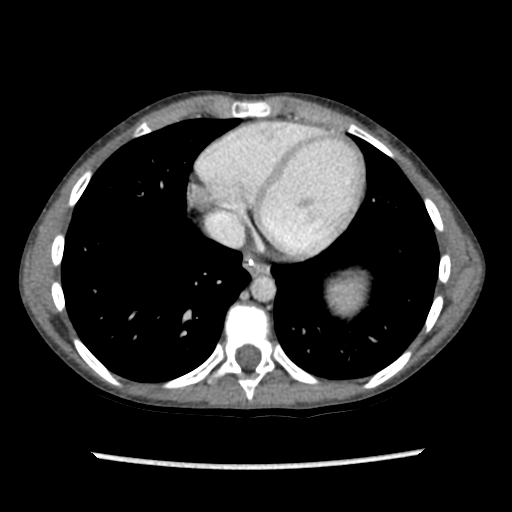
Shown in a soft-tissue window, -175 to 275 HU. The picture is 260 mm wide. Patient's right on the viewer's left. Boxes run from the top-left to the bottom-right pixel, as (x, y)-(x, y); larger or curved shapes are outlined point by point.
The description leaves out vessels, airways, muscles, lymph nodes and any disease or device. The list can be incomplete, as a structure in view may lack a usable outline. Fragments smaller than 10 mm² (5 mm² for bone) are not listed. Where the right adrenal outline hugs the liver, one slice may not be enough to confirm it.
Transverse CT slice, girl aged 9, with intravenous and oral contrast.
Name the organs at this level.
Right lung, heart, spinal canal, esophagus, left lung and spleen.
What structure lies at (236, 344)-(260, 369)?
Spinal canal.
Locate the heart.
Outline (257, 120) (295, 121) (333, 130) (350, 138) (363, 158) (365, 189) (359, 206) (341, 233) (310, 257) (280, 262) (247, 249) (230, 247) (208, 236) (187, 212) (187, 185) (200, 153) (222, 134).
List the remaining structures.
Right lung: outline (196, 118) (236, 118) (239, 121) (206, 145) (193, 161) (185, 189) (186, 215) (207, 238) (239, 252) (241, 266) (250, 278) (227, 309) (219, 338) (203, 362) (164, 381) (135, 381) (110, 370) (84, 344) (72, 324) (62, 288) (66, 234) (74, 208) (92, 176) (114, 152) (135, 138) with a hole (187, 309) (192, 311) (192, 317) (182, 322) (181, 317)
Esophagus: (243, 254)-(262, 277)
Left lung: outline (353, 137) (364, 140) (392, 159) (416, 189) (433, 225) (439, 265) (425, 321) (406, 349) (371, 375) (334, 380) (304, 370) (280, 345) (273, 327) (276, 283) (270, 270) (275, 263) (300, 262) (316, 256) (347, 228) (354, 217) (365, 194) (366, 169) with a hole (353, 266) (369, 273) (369, 297) (356, 315) (342, 319) (327, 307) (323, 297) (324, 283) (335, 272)
Spleen: (329, 275)-(366, 313)
Skeleton: (51, 236)-(63, 264); (51, 283)-(64, 310); (69, 172)-(89, 205); outline (75, 340) (80, 342) (90, 352) (117, 382) (117, 384) (112, 383) (102, 377) (84, 360) (76, 348); (133, 123)-(150, 136); outline (218, 345) (221, 346) (223, 356) (203, 378) (185, 386) (166, 386) (169, 382) (191, 372) (204, 363) (211, 356); outline (238, 305) (253, 306) (264, 313) (267, 323) (265, 338) (272, 349) (269, 358) (273, 363) (273, 368) (261, 377) (253, 388) (250, 399) (239, 381) (253, 380) (259, 375) (256, 368) (261, 361) (262, 355) (261, 350) (254, 344) (244, 343) (235, 349) (234, 359) (240, 367) (239, 373) (225, 372) (217, 375) (228, 359) (225, 349) (228, 337) (226, 332) (228, 316) (231, 309); (229, 103)-(269, 116); outline (278, 345) (291, 362) (315, 380) (314, 383) (300, 381) (291, 375) (274, 356) (274, 350); outline (351, 125) (361, 128) (373, 138) (383, 144) (392, 154) (388, 155) (366, 139) (350, 132) (349, 129); outline (408, 352) (409, 357) (407, 361) (393, 375) (373, 387) (365, 386) (377, 373); (426, 199)-(443, 230); (426, 297)-(442, 330); (439, 255)-(450, 282)
Outer skin contour: outline (197, 90) (298, 92) (340, 102) (367, 116) (405, 144) (449, 195) (480, 246) (484, 260) (483, 284) (475, 305) (457, 333) (411, 376) (372, 397) (315, 409) (163, 407) (131, 401) (96, 387) (67, 365) (40, 335) (21, 298) (19, 269) (28, 236) (50, 196) (84, 152) (118, 124) (158, 100)